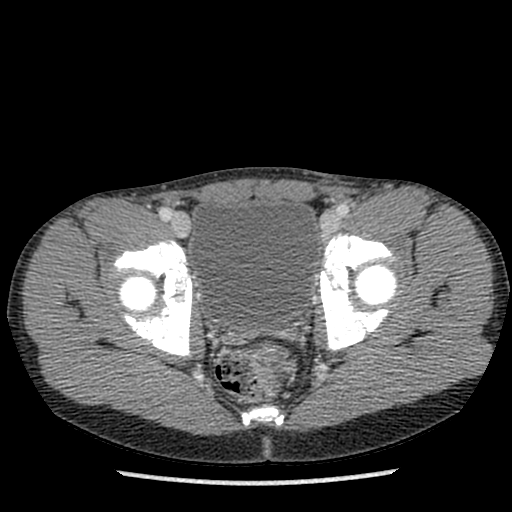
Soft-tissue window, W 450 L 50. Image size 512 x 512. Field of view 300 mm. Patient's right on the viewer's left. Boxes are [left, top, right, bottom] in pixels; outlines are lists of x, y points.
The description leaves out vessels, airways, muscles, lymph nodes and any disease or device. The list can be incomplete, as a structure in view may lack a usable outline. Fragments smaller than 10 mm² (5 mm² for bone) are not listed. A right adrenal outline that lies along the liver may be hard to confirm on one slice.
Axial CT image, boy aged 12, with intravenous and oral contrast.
On this slice:
Right femoral head at [120, 277, 154, 309]. The urinary bladder is at outline 256,201 304,203 312,209 316,219 318,263 311,302 302,319 284,326 261,327 208,319 190,264 188,243 194,226 193,211 198,204 235,205. The rectum is at outline 241,339 280,343 294,353 297,362 296,374 284,398 270,403 243,403 229,399 217,388 210,370 212,354 218,346. Left femoral head at [356, 266, 394, 304]. Other bones: outline 162,242 174,242 181,248 185,257 186,272 191,281 189,350 184,355 158,348 139,335 126,320 127,316 139,320 162,313 165,307 165,276 140,269 119,267 116,261 126,251 144,250; [242, 407, 283, 424]; outline 343,235 379,242 389,251 386,257 378,257 355,268 347,268 347,296 353,309 367,313 385,310 387,313 376,328 368,331 361,340 333,349 328,344 320,296 320,274 325,269 325,251 328,243 333,238. Skin surface at outline 255,166 304,168 416,182 456,200 485,224 497,242 510,273 510,298 489,360 465,402 441,425 403,443 368,455 315,465 206,467 175,463 110,445 64,422 34,383 8,318 12,274 28,240 58,212 98,192 157,184 215,170.